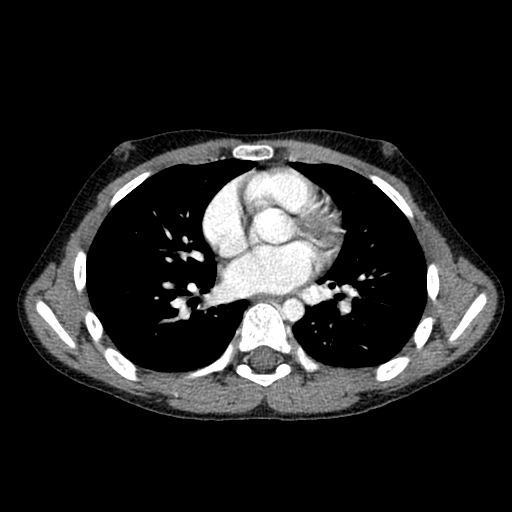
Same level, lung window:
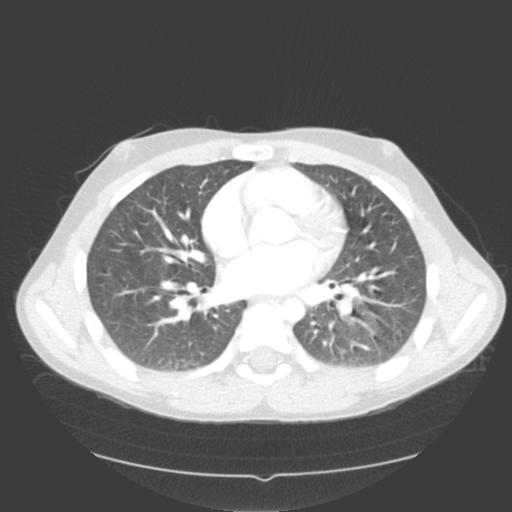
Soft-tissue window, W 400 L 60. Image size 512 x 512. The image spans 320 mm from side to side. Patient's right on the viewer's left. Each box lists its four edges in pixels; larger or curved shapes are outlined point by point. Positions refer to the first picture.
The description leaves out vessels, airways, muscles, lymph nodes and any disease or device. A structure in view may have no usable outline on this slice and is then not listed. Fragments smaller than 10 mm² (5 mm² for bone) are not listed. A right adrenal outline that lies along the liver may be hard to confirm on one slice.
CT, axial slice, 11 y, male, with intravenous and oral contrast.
Structures:
| Structure | Location |
|---|---|
| Right lung | outline (222, 160) (239, 160) (252, 165) (225, 182) (208, 201) (201, 216) (201, 235) (215, 264) (213, 284) (204, 291) (194, 281) (180, 286) (163, 279) (159, 286) (175, 292) (168, 303) (176, 313) (162, 317) (154, 325) (157, 328) (181, 320) (187, 322) (194, 312) (205, 315) (211, 308) (241, 300) (246, 302) (245, 308) (225, 348) (212, 361) (187, 369) (157, 369) (141, 365) (115, 343) (92, 306) (86, 271) (88, 253) (114, 207) (149, 178) (182, 164) (201, 166) with a hole (152, 209) (175, 238) (172, 242) (165, 236) with a hole (187, 209) (190, 217) (184, 220) (179, 214) with a hole (184, 233) (195, 241) (194, 247) (206, 255) (203, 264) (193, 260) (187, 264) (179, 259) (168, 264) (163, 260) (157, 248) (182, 248) (180, 238) |
| Heart | outline (275, 167) (296, 171) (321, 188) (333, 202) (343, 229) (337, 254) (323, 274) (294, 291) (256, 291) (241, 298) (212, 303) (210, 294) (217, 278) (218, 259) (203, 230) (206, 209) (214, 196) (238, 176) |
| Esophagus | left=251, top=293, right=282, bottom=303 |
| Vertebral canal | left=252, top=348, right=275, bottom=372 |
| Left lung | outline (299, 163) (338, 166) (369, 181) (405, 217) (421, 250) (425, 263) (423, 309) (405, 342) (383, 361) (358, 365) (323, 361) (311, 355) (294, 334) (294, 325) (323, 302) (334, 302) (339, 316) (349, 324) (358, 322) (351, 315) (354, 305) (375, 300) (362, 295) (355, 285) (392, 273) (385, 271) (376, 275) (378, 269) (374, 267) (346, 283) (326, 277) (342, 250) (348, 228) (336, 199) (298, 169) (296, 165) with a hole (352, 341) (362, 343) (369, 348) (365, 350) (359, 346) (352, 346) (350, 344) |
| Bone | outline (39, 302) (42, 302) (50, 309) (58, 323) (74, 343) (73, 347) (68, 345) (38, 312) (36, 306); left=73, top=252, right=85, bottom=289; left=86, top=312, right=102, bottom=340; outline (108, 349) (115, 350) (132, 364) (135, 369) (135, 379) (128, 379) (124, 377) (108, 363) (105, 356) (105, 352); outline (146, 172) (148, 173) (148, 175) (140, 183) (116, 202) (113, 204) (111, 203) (115, 194) (122, 187) (134, 178); outline (230, 345) (232, 347) (232, 350) (229, 359) (221, 369) (210, 371) (202, 375) (192, 375) (220, 359); left=234, top=146, right=271, bottom=159; outline (242, 364) (246, 365) (251, 372) (256, 375) (274, 374) (276, 372) (276, 369) (281, 364) (286, 364) (289, 366) (290, 370) (284, 376) (264, 386) (240, 375) (237, 372) (237, 368); left=239, top=303, right=290, bottom=352; left=298, top=348, right=315, bottom=369; outline (372, 176) (378, 177) (391, 186) (403, 198) (411, 210) (412, 214) (410, 216) (407, 215) (373, 181) (371, 178); left=377, top=357, right=408, bottom=380; left=414, top=318, right=432, bottom=347; left=427, top=265, right=439, bottom=299; outline (481, 294) (483, 294) (486, 299) (482, 308) (463, 331) (455, 339) (450, 340) (450, 336) (459, 325) (470, 306) |
| Body surface (skin) | outline (302, 128) (348, 132) (383, 140) (394, 146) (423, 178) (455, 229) (496, 276) (504, 296) (501, 318) (491, 337) (465, 364) (406, 397) (355, 415) (293, 421) (206, 421) (155, 413) (83, 385) (56, 370) (37, 352) (19, 320) (17, 303) (20, 290) (82, 186) (119, 145) (175, 130) (267, 134) |